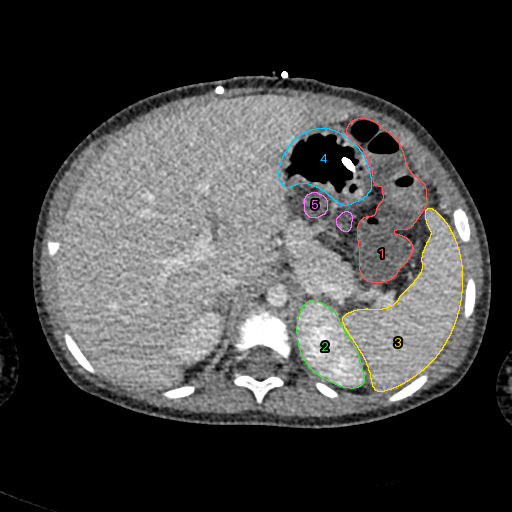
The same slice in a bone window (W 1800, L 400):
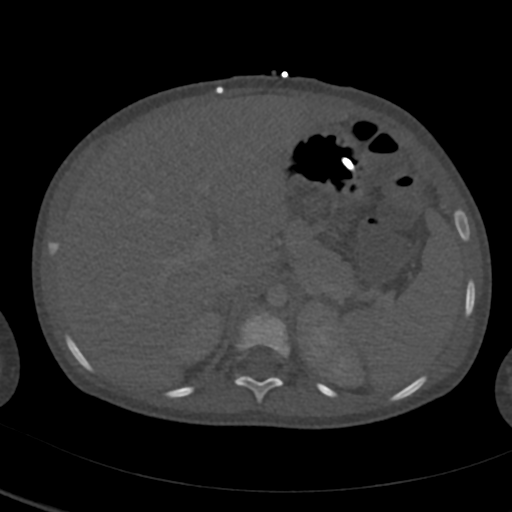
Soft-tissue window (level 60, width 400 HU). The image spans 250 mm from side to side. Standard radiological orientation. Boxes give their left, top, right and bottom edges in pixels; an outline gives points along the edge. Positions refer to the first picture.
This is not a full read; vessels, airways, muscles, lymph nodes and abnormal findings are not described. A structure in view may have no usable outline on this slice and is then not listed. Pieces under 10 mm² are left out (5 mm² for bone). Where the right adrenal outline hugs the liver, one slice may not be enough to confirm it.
Transverse CT slice, 3-year-old male, with contrast.
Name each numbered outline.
1: large intestine
2: left kidney
3: spleen
4: stomach
5: small intestine
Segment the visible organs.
[{"structure": "liver", "location": ["outline (253, 96) (305, 100) (335, 108) (348, 116) (303, 129) (285, 146) (276, 176) (284, 190) (286, 218) (273, 237) (271, 263) (257, 280) (220, 291) (210, 308) (197, 313) (179, 328) (173, 338) (171, 353) (182, 368) (180, 380) (169, 385) (148, 386) (115, 377) (85, 353) (70, 328) (60, 298) (60, 239) (76, 191) (101, 155) (133, 130) (190, 108)"]},
{"structure": "right kidney", "location": ["outline (205, 312) (215, 312) (219, 315) (219, 335) (215, 345) (205, 356) (197, 361) (190, 363) (179, 361) (173, 354) (173, 345) (177, 334) (191, 320)"]},
{"structure": "right adrenal gland", "location": ["left=221, top=302, right=227, bottom=333"]},
{"structure": "spinal canal", "location": ["outline (256, 347) (264, 347) (269, 349) (276, 358) (275, 370) (266, 377) (256, 377) (251, 375) (245, 368) (244, 359) (247, 353)"]},
{"structure": "stomach", "location": ["outline (316, 128) (329, 128) (341, 133) (362, 152) (371, 177) (371, 189) (366, 196) (351, 204) (342, 205) (313, 185) (298, 183) (285, 187) (280, 182) (278, 170) (286, 149) (297, 136)"]},
{"structure": "pancreas", "location": ["outline (291, 220) (298, 220) (303, 223) (318, 242) (327, 246) (348, 264) (356, 279) (356, 284) (352, 289) (342, 290) (329, 287) (306, 277) (296, 269) (288, 255) (284, 240) (284, 229)"]},
{"structure": "left kidney", "location": ["outline (309, 300) (325, 304) (337, 315) (359, 356) (364, 375) (364, 381) (360, 386) (343, 387) (328, 381) (313, 371) (302, 357) (296, 326) (300, 310)"]},
{"structure": "left adrenal gland", "location": ["left=297, top=290, right=305, bottom=306"]},
{"structure": "small intestine", "location": ["outline (311, 192) (317, 192) (323, 195) (327, 200) (327, 210) (324, 214) (318, 217) (309, 217) (304, 211) (304, 198) (307, 194)", "left=336, top=211, right=352, bottom=231"]},
{"structure": "spleen", "location": ["outline (427, 208) (432, 208) (444, 219) (459, 249) (462, 265) (459, 310) (442, 349) (423, 370) (396, 387) (377, 391) (342, 317) (357, 309) (381, 309) (392, 305) (418, 276) (422, 268) (422, 252) (431, 233) (425, 219)"]},
{"structure": "large intestine", "location": ["outline (357, 118) (375, 121) (397, 139) (408, 168) (426, 188) (427, 203) (416, 221) (407, 229) (394, 231) (411, 242) (412, 252) (397, 273) (382, 282) (367, 281) (359, 270) (357, 226) (363, 217) (375, 213) (383, 195) (382, 188) (373, 182) (366, 155) (346, 133) (348, 124)"]},
{"structure": "bones", "location": ["left=49, top=242, right=58, bottom=253", "left=66, top=337, right=91, bottom=369", "left=167, top=386, right=192, bottom=397", "outline (239, 376) (248, 376) (259, 382) (271, 377) (275, 377) (281, 381) (281, 384) (270, 388) (260, 399) (258, 399) (253, 391) (248, 387) (238, 385) (235, 382) (235, 380)", "outline (262, 313) (267, 313) (277, 318) (284, 324) (286, 343) (289, 348) (289, 351) (286, 355) (282, 355) (264, 344) (256, 344) (243, 349) (239, 346) (242, 338) (243, 325) (252, 316) (256, 316)", "left=317, top=384, right=335, bottom=397", "left=392, top=376, right=425, bottom=399", "left=454, top=210, right=469, bottom=240", "left=465, top=281, right=475, bottom=314"]},
{"structure": "skin surface", "location": ["left=1, top=321, right=17, bottom=401", "outline (260, 74) (318, 80) (360, 90) (394, 104) (433, 137) (469, 191) (487, 239) (491, 297) (485, 330) (475, 358) (465, 374) (442, 395) (391, 417) (345, 427) (304, 429) (246, 424) (206, 425) (145, 415) (101, 399) (80, 388) (56, 360) (36, 309) (32, 250) (44, 197) (62, 163) (97, 126) (139, 100) (180, 86)", "left=496, top=357, right=510, bottom=419"]}]